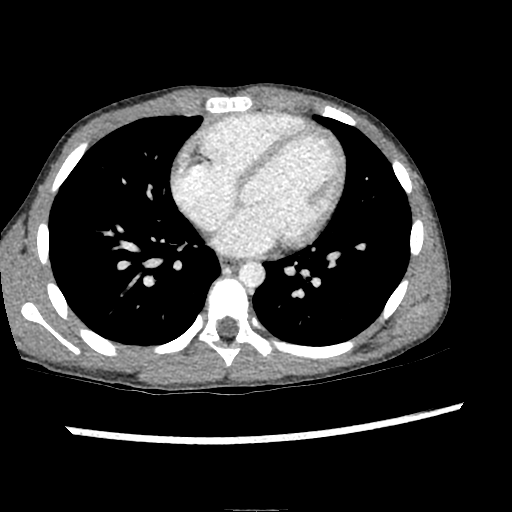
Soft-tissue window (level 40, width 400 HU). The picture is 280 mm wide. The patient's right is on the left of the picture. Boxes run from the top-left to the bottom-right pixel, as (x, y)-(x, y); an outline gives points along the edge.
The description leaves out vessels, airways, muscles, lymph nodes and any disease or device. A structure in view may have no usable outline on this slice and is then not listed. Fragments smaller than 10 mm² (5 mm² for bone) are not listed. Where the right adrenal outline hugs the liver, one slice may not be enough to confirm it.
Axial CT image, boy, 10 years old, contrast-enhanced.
Structures:
Right lung: outline (157, 116) (202, 118) (199, 126) (177, 150) (167, 181) (177, 209) (195, 229) (203, 245) (214, 252) (219, 274) (211, 282) (203, 306) (193, 322) (180, 335) (164, 343) (139, 345) (115, 341) (97, 333) (68, 304) (50, 262) (48, 221) (60, 187) (99, 140) (127, 124) with a hole (148, 183) (154, 187) (152, 200) (145, 194) with a hole (97, 229) (111, 229) (116, 235) (113, 238) (105, 236) with a hole (118, 239) (132, 241) (142, 251) (138, 254) (111, 250) with a hole (184, 240) (188, 245) (181, 252) (176, 252) (176, 247) (170, 245) with a hole (148, 257) (162, 257) (164, 262) (157, 268) (146, 269) (120, 297) (119, 293) (143, 268) (141, 263) with a hole (121, 259) (132, 264) (124, 270) (117, 270) (115, 265) with a hole (175, 259) (182, 261) (182, 268) (177, 272) (171, 267) with a hole (146, 273) (151, 273) (157, 280) (151, 288) (141, 282). Heart: outline (270, 111) (307, 118) (337, 140) (345, 162) (341, 192) (328, 219) (306, 245) (274, 259) (225, 255) (204, 239) (178, 207) (171, 190) (172, 166) (184, 144) (202, 127) (233, 116). The spinal canal is at outline (225, 317) (233, 318) (237, 324) (237, 331) (230, 337) (221, 336) (217, 330) (220, 321). Esophagus: (220, 257)-(240, 272). The left lung is at outline (320, 116) (356, 128) (391, 165) (411, 213) (409, 260) (383, 308) (364, 329) (338, 343) (303, 345) (285, 341) (271, 333) (258, 318) (252, 297) (266, 279) (266, 262) (275, 262) (308, 247) (312, 252) (316, 250) (314, 241) (332, 219) (344, 192) (346, 154) (333, 131) (315, 119) with a hole (361, 241) (367, 244) (363, 252) (354, 248) with a hole (336, 249) (342, 253) (336, 261) (338, 265) (328, 269) (325, 267) (325, 255) with a hole (294, 260) (298, 263) (298, 270) (306, 267) (321, 279) (322, 284) (315, 288) (308, 279) (304, 280) (299, 275) (286, 276) (283, 267) with a hole (298, 287) (306, 294) (302, 298) (292, 298) (289, 294). The bones are at outline (27, 302) (32, 303) (37, 308) (45, 322) (65, 340) (75, 346) (79, 350) (79, 353) (74, 353) (40, 323) (26, 319) (21, 313) (21, 308); outline (41, 224) (44, 224) (46, 226) (48, 232) (48, 250) (46, 261) (44, 263) (42, 263) (40, 260) (37, 252) (37, 231); outline (50, 283) (58, 288) (65, 300) (67, 307) (67, 314) (65, 318) (62, 317) (56, 311) (50, 301) (47, 292) (47, 286); outline (82, 144) (86, 145) (83, 153) (62, 182) (56, 189) (53, 190) (52, 186) (55, 177) (62, 164) (66, 158); outline (81, 330) (91, 331) (108, 341) (114, 347) (115, 354) (105, 355) (97, 352) (85, 342) (80, 334); outline (199, 315) (202, 318) (202, 326) (183, 348) (174, 352) (167, 353) (158, 353) (155, 350) (157, 347) (166, 344) (182, 335) (194, 323); outline (227, 278) (237, 281) (245, 290) (248, 324) (253, 332) (268, 342) (271, 348) (268, 354) (263, 355) (250, 343) (237, 341) (239, 321) (229, 315) (225, 315) (216, 320) (215, 328) (218, 339) (212, 343) (217, 347) (225, 349) (239, 349) (229, 365) (226, 364) (225, 360) (215, 349) (199, 337) (208, 321) (209, 296) (216, 283); outline (239, 96) (246, 97) (251, 102) (251, 105) (243, 111) (226, 111) (218, 113) (212, 112) (207, 108) (207, 102) (211, 98) (234, 98); outline (274, 342) (308, 347) (324, 347) (350, 342) (352, 346) (347, 351) (336, 356) (327, 358) (312, 358) (299, 356) (287, 351) (283, 351) (279, 349); (323, 106)-(355, 124); outline (404, 281) (407, 282) (407, 287) (401, 301) (390, 315) (384, 317) (384, 309) (386, 303) (394, 291); (393, 161)-(412, 192); outline (418, 220) (422, 224) (424, 235) (420, 250) (416, 254) (414, 254) (410, 246) (410, 235) (413, 225). The skin surface is at outline (256, 83) (298, 86) (344, 100) (380, 121) (408, 153) (431, 197) (447, 254) (450, 294) (446, 313) (438, 328) (417, 346) (383, 363) (292, 386) (211, 389) (191, 393) (136, 390) (57, 375) (25, 358) (16, 344) (1, 301) (1, 228) (21, 205) (66, 131) (88, 114) (140, 94) (184, 85) (239, 86).